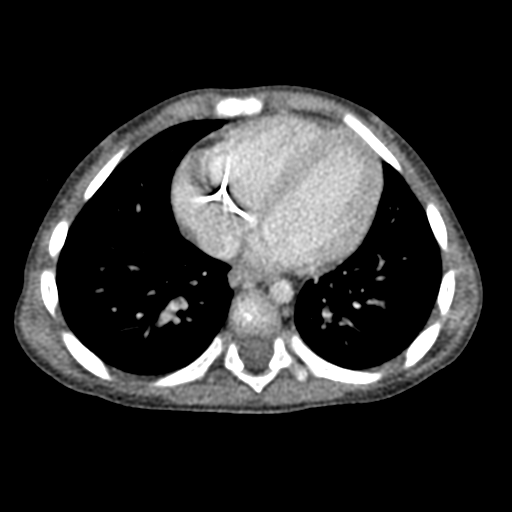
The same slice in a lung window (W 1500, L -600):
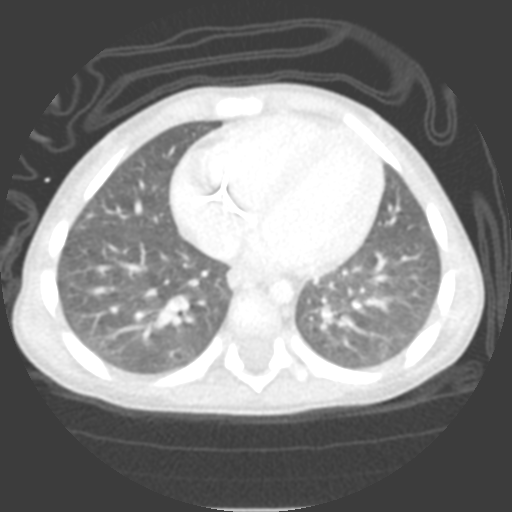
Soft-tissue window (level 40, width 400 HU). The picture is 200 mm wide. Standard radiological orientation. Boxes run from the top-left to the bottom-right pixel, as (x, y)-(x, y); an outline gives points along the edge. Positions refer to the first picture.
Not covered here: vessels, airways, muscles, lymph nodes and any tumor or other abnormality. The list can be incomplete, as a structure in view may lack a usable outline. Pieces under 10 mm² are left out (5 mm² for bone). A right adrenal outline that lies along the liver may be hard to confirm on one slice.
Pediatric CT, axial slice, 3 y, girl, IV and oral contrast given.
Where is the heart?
Outline (272, 114) (312, 116) (345, 126) (369, 146) (379, 164) (381, 189) (367, 231) (341, 262) (318, 273) (288, 276) (223, 260) (192, 243) (183, 233) (174, 212) (172, 183) (180, 163) (190, 150) (223, 126).
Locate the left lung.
Outline (387, 164) (403, 179) (425, 214) (439, 250) (439, 286) (425, 322) (397, 354) (367, 367) (344, 367) (318, 354) (304, 340) (296, 326) (296, 302) (308, 282) (317, 284) (363, 243) (382, 197) (384, 166) with a hole (378, 253) (386, 260) (380, 272) (386, 276) (382, 282) (374, 280) with a hole (374, 295) (387, 299) (384, 310) (363, 303) with a hole (323, 297) (335, 312) (335, 320) (324, 330) (319, 326) with a hole (343, 315) (353, 321) (354, 328) (340, 327) (336, 323).
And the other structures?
Right lung: outline (198, 120) (219, 120) (222, 123) (194, 142) (179, 160) (169, 183) (169, 205) (179, 234) (204, 254) (228, 266) (225, 277) (231, 297) (227, 313) (207, 346) (185, 365) (160, 373) (126, 371) (105, 361) (69, 326) (56, 282) (60, 254) (77, 216) (124, 160) (161, 132) with a hole (176, 295) (187, 298) (187, 313) (192, 321) (154, 328) (144, 339) (142, 332) (145, 326) (154, 321) (159, 310)
Esophagus: (238, 271)-(265, 287)
Spinal canal: (240, 338)-(270, 368)
Bones: (41, 272)-(57, 313); (49, 222)-(67, 255); outline (66, 335) (73, 336) (100, 361) (107, 374) (106, 378) (96, 375) (90, 371) (73, 356) (64, 340) (64, 336); outline (120, 152) (121, 156) (105, 179) (89, 197) (86, 197) (85, 191) (92, 180) (101, 169) (116, 154); outline (216, 338) (218, 338) (221, 341) (221, 349) (202, 375) (194, 379) (172, 385) (164, 385) (160, 383) (168, 376) (187, 367) (198, 359) (211, 346); (217, 98)-(261, 115); outline (278, 339) (283, 342) (284, 349) (290, 357) (291, 362) (279, 368) (273, 377) (263, 385) (259, 391) (256, 391) (249, 383) (241, 379) (225, 364) (228, 349) (232, 345) (236, 349) (237, 355) (247, 372) (250, 374) (262, 374) (269, 366) (270, 361) (274, 355) (274, 344); (244, 313)-(251, 319); outline (294, 336) (296, 336) (302, 344) (316, 356) (332, 365) (346, 370) (378, 375) (372, 381) (356, 384) (341, 382) (318, 376) (311, 370) (306, 362) (294, 349) (292, 345) (292, 338); (298, 370)-(305, 379); outline (347, 114) (355, 118) (366, 127) (384, 145) (397, 160) (399, 165) (398, 168) (384, 159) (358, 133) (348, 125) (344, 120) (344, 117); outline (436, 324) (438, 324) (439, 327) (433, 343) (418, 360) (409, 366) (406, 365) (408, 359) (407, 353) (410, 346) (422, 332); (427, 205)-(446, 247); (438, 271)-(454, 314)
Skin surface: outline (266, 84) (305, 86) (346, 98) (388, 124) (423, 161) (449, 203) (479, 270) (481, 307) (475, 328) (464, 348) (430, 377) (390, 397) (265, 415) (130, 407) (82, 393) (53, 379) (20, 344) (14, 314) (30, 248) (66, 179) (109, 134) (173, 96) (204, 88)